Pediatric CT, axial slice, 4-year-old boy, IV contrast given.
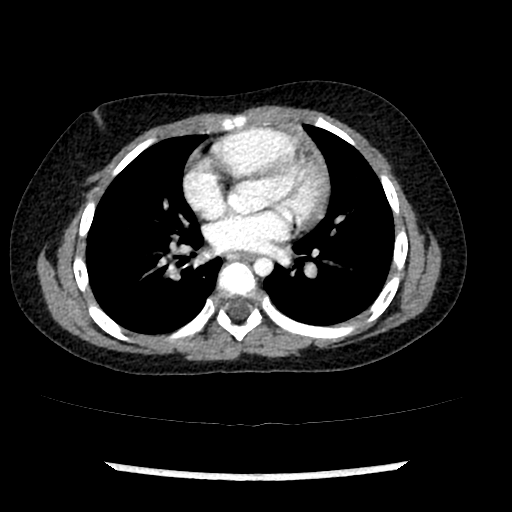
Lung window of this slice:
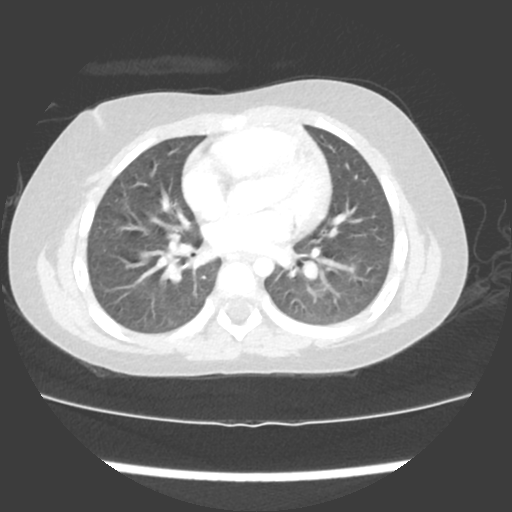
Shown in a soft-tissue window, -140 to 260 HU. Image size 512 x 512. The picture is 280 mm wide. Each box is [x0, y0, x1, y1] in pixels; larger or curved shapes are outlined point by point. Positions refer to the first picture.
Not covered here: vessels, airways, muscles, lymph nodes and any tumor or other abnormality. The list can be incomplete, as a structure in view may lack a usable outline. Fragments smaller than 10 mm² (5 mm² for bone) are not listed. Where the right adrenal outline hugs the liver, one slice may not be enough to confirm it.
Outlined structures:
| Structure | Location |
|---|---|
| Spinal canal | [229, 301, 249, 319] |
| Right lung | outline 182,136 203,137 187,156 181,173 183,199 195,217 202,242 194,247 180,241 179,233 187,230 190,223 178,211 180,224 170,227 172,231 167,236 167,248 144,254 157,254 158,259 138,281 164,268 161,278 178,282 182,272 188,268 194,271 217,258 221,264 211,292 193,317 169,331 142,333 121,325 98,302 90,284 86,261 88,233 96,209 114,179 145,150 163,140 with a hole 164,195 171,204 166,212 161,208 |
| Left lung | outline 306,126 330,132 363,157 381,185 393,220 393,247 381,288 358,313 324,325 299,321 287,315 277,307 264,287 264,281 277,266 287,270 291,278 297,273 308,280 319,277 326,287 323,266 326,270 354,270 321,257 318,247 313,247 308,253 298,253 294,249 294,245 325,218 332,195 328,164 with a hole 347,209 353,212 337,226 338,232 331,238 327,235 333,225 331,221 |
| Heart | outline 285,124 298,126 323,159 329,183 324,214 305,234 275,247 250,249 210,243 184,192 183,178 188,160 207,140 |
| Esophagus | [236, 251, 255, 262] |
| Bones | outline 77,258 79,258 82,261 87,272 87,283 83,290 79,288 73,271 73,265; [79, 203, 94, 235]; outline 91,306 95,306 111,319 118,326 120,332 127,339 120,339 115,337 101,328 89,313 89,308; outline 149,139 151,139 152,141 120,171 114,174 113,171 126,155 139,144; outline 209,299 211,300 214,308 202,327 192,334 172,338 172,335 190,323 201,312; outline 255,309 259,312 261,316 260,322 247,332 240,340 238,340 234,335 224,328 218,322 217,319 220,310 223,310 233,326 242,326 247,323 248,317; outline 234,263 244,265 253,277 253,287 247,291 245,295 235,293 231,296 227,296 222,293 223,290 220,289 218,286 218,281 222,270; [222, 117, 245, 129]; outline 265,297 267,297 269,303 279,313 295,322 315,327 351,327 352,329 345,335 336,338 316,338 311,336 305,336 298,333 293,333 284,329 270,317 262,305 263,299; outline 320,117 345,132 351,138 353,143 350,143 335,133 316,125 316,122; outline 395,277 398,278 398,285 391,301 376,318 369,321 368,320 373,313 371,310 373,304 385,286; outline 382,176 387,177 395,189 398,198 399,208 397,212 392,208 388,201 381,180; outline 402,231 404,232 407,239 407,252 403,265 401,268 398,268 394,261 394,248 396,238 |
| Skin surface | outline 308,80 350,84 387,100 411,122 445,177 461,218 466,268 457,299 436,326 387,357 339,371 143,375 118,371 77,357 54,343 30,322 18,304 11,282 9,245 12,225 18,204 38,166 78,117 97,106 130,96 162,93 227,95 |